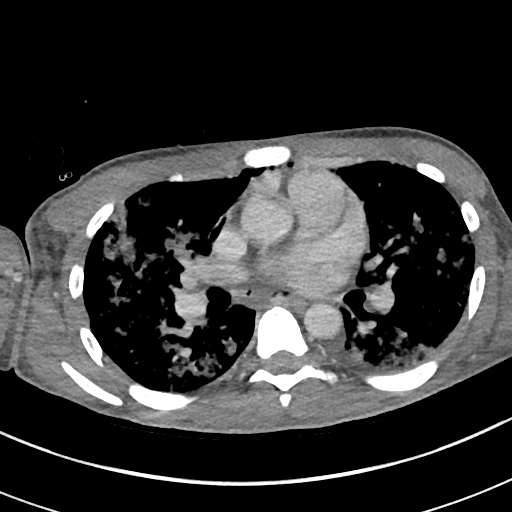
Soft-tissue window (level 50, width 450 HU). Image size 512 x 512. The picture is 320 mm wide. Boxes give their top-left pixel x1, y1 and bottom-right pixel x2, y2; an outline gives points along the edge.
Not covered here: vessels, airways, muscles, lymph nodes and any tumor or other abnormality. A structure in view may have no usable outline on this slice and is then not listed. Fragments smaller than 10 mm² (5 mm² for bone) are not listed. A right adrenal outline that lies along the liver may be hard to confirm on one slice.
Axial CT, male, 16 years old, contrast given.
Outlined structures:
| Organ or tissue | Where |
|---|---|
| Spinal canal | x1=270 y1=350 x2=294 y2=373 |
| Right lung | outline [247, 168, 257, 169, 259, 173, 249, 178, 241, 193, 217, 219, 214, 226, 220, 228, 208, 253, 189, 246, 199, 235, 195, 231, 182, 231, 180, 219, 177, 227, 168, 229, 170, 235, 164, 240, 164, 247, 181, 267, 179, 285, 170, 283, 168, 287, 173, 294, 173, 309, 182, 323, 180, 327, 173, 327, 161, 319, 157, 328, 161, 336, 173, 334, 189, 338, 196, 328, 202, 329, 207, 325, 206, 310, 210, 301, 207, 293, 211, 288, 219, 288, 229, 295, 231, 305, 240, 305, 255, 313, 251, 337, 226, 369, 215, 352, 206, 351, 193, 358, 190, 347, 164, 340, 162, 348, 166, 352, 173, 351, 167, 375, 181, 378, 189, 373, 203, 378, 205, 382, 186, 391, 171, 387, 167, 390, 151, 389, 133, 379, 116, 363, 92, 332, 83, 292, 84, 267, 90, 244, 102, 225, 110, 224, 115, 233, 109, 233, 103, 240, 103, 256, 113, 262, 119, 259, 131, 266, 138, 251, 136, 239, 128, 232, 126, 204, 131, 196, 158, 182, 235, 178] with a hole [145, 252, 154, 252, 158, 257, 148, 263, 145, 276, 140, 280, 134, 272, 145, 259] with a hole [110, 275, 122, 278, 116, 290, 108, 279] with a hole [115, 294, 124, 298, 117, 305, 109, 300] with a hole [230, 336, 238, 345, 231, 356, 224, 352, 221, 343, 222, 339] |
| Left lung | outline [377, 160, 413, 168, 449, 192, 467, 227, 474, 248, 474, 263, 461, 316, 440, 343, 436, 346, 420, 344, 373, 363, 348, 338, 342, 308, 345, 306, 344, 296, 356, 287, 360, 270, 372, 270, 384, 257, 371, 251, 363, 202, 337, 172, 345, 166] with a hole [392, 266, 395, 268, 391, 278, 395, 299, 391, 310, 384, 316, 367, 312, 363, 307, 364, 288, 381, 283] with a hole [369, 319, 376, 322, 375, 328, 364, 336, 357, 334, 357, 323] |
| Esophagus | x1=267 y1=287 x2=305 y2=312 |
| Bones | outline [62, 362, 69, 364, 77, 372, 92, 383, 104, 391, 117, 397, 121, 401, 121, 403, 119, 405, 116, 405, 87, 392, 65, 371, 62, 366]; x1=69 y1=265 x2=83 y2=297; outline [82, 328, 88, 329, 97, 341, 101, 349, 101, 365, 97, 364, 92, 359, 84, 347, 80, 337, 80, 330]; outline [109, 203, 113, 205, 111, 213, 91, 236, 87, 235, 86, 228, 90, 220, 100, 208]; outline [133, 385, 139, 385, 149, 390, 180, 395, 185, 398, 192, 399, 183, 407, 170, 410, 159, 410, 140, 403, 135, 399, 129, 392, 130, 387]; x1=245 y1=146 x2=289 y2=166; outline [305, 365, 310, 365, 316, 370, 320, 370, 325, 374, 332, 374, 335, 377, 331, 380, 322, 379, 319, 377, 307, 377, 295, 383, 286, 390, 281, 390, 274, 384, 265, 380, 250, 381, 250, 378, 259, 369, 265, 370, 272, 375, 276, 376, 280, 374, 294, 374]; x1=257 y1=306 x2=307 y2=358; x1=280 y1=394 x2=290 y2=406; outline [431, 361, 435, 362, 436, 364, 435, 371, 422, 384, 413, 389, 403, 391, 382, 390, 368, 382, 368, 378, 374, 376, 395, 375, 403, 373]; outline [419, 163, 428, 164, 438, 169, 443, 174, 443, 181, 437, 181, 420, 172, 417, 168, 417, 165]; x1=461 y1=202 x2=479 y2=231; x1=468 y1=267 x2=485 y2=318 |
| Skin surface | outline [367, 126, 413, 128, 452, 142, 479, 166, 510, 214, 510, 360, 388, 413, 318, 429, 259, 434, 212, 434, 146, 427, 101, 415, 1, 371, 1, 226, 21, 230, 34, 211, 56, 191, 68, 187, 99, 164, 124, 154, 174, 145, 255, 140] |